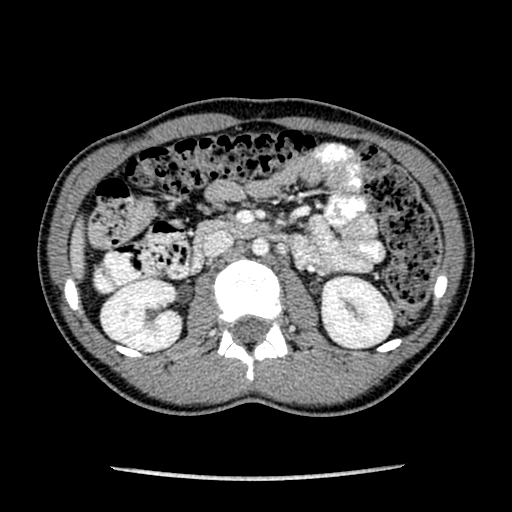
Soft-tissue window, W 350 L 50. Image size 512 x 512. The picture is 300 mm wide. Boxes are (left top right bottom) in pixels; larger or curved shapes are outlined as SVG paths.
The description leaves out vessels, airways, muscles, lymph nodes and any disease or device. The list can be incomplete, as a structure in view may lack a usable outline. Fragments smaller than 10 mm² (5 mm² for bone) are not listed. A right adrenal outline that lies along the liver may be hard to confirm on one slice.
Pediatric CT, axial slice, male, 12 years old, IV and oral contrast given.
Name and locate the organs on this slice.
Liver: (70 218 84 278). Large intestine at outline M114 176L121 178L135 196L152 198L157 210L185 219L190 244L188 277H143L105 295L92 288V271L105 252L89 245L87 222L96 204L95 186L102 179Z; outline M290 128L311 134L319 144L305 155L274 167L267 176L254 175L242 182L230 178L213 179L200 188H194L188 195L178 197L157 185H135L124 175L125 161L149 146L169 145L187 137L199 139L208 135L251 131L276 133Z; outline M362 141L379 147L392 163L400 164L409 173L417 185L419 196L432 210L441 234L442 253L432 290L417 319L403 327L396 323L391 306L394 301L385 282L391 254L364 195L355 153Z. Right kidney at outline M145 279L161 280L175 288L176 297L165 308L175 311L181 317L179 337L169 347L154 352H144L114 341L107 336L100 323V309L110 296L130 284Z. The duodenum is at outline M209 219L229 221L241 225L250 224L254 221H262L268 223L271 228L265 234L248 238L234 237L223 228H216L207 232L201 239V253L203 255L204 262L200 269L196 273L192 274L191 256L194 231L200 222Z. Small intestine: outline M325 142L341 143L355 155L363 199L377 226L376 237L386 248L385 258L374 265L372 271L328 273L311 265L300 270L286 241L265 237L272 230L286 234L303 232L308 218L324 210L329 193L324 183L308 187L297 179L281 195L269 198L247 195L246 199L238 201L209 202L203 196L205 188L216 180H229L240 185L266 180L279 167L303 158Z. Spinal canal: (231 315 268 342). Left kidney: outline M338 276H354L368 282L387 302L393 316V324L381 342L371 347L350 348L339 345L327 333L321 318L323 287L326 282Z. Bones at (65 280 78 309); (116 346 140 357); outline M242 259L265 266L276 277L279 285L277 298L281 309L273 318L246 313L228 322L220 317L223 311L215 296L216 278L230 264Z; outline M225 331L231 336L232 342L242 347L252 359V379H249L246 375L248 365L245 362L236 357H226L218 352Z; outline M275 323L281 333L287 352L282 356H276L274 358L265 357L261 360L257 359L254 355L255 349L266 339V335Z; (378 339 400 351); (434 276 446 297). The skin surface is at outline M228 96L304 98L369 116L425 145L447 168L461 193L471 223L474 248L473 274L463 308L446 337L419 368L391 394L366 409L323 418L295 415L256 403L203 415H168L151 411L125 399L101 381L69 346L50 314L40 284L37 244L48 196L64 167L80 151L105 136L188 102Z.